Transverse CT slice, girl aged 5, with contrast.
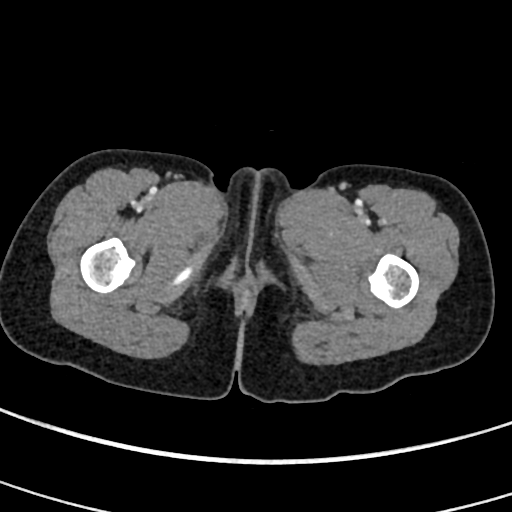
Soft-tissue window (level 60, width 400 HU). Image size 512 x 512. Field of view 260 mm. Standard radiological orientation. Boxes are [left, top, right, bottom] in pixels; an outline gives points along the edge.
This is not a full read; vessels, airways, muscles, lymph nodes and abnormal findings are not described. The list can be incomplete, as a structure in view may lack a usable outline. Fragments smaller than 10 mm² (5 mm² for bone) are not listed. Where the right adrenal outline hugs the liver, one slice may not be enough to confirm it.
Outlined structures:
- Right proximal femur: outline 112,237 117,237 122,242 127,255 134,260 135,263 130,270 129,276 118,287 109,292 98,292 91,289 84,281 80,271 80,259 89,247; about 5.7 cm² on this slice
- Other bones: [175, 268, 190, 283]; outline 386,254 393,254 407,262 418,275 418,288 415,295 407,303 397,308 388,305 370,289 368,278 375,271 381,258
- Outer skin contour: outline 109,149 185,156 200,162 220,178 243,168 264,167 301,184 327,170 350,164 393,166 443,178 468,200 485,236 494,280 494,308 489,331 469,358 451,368 405,379 375,393 344,395 314,403 266,403 241,393 211,400 160,395 114,385 37,359 1,334 1,256 32,204 61,171 87,154